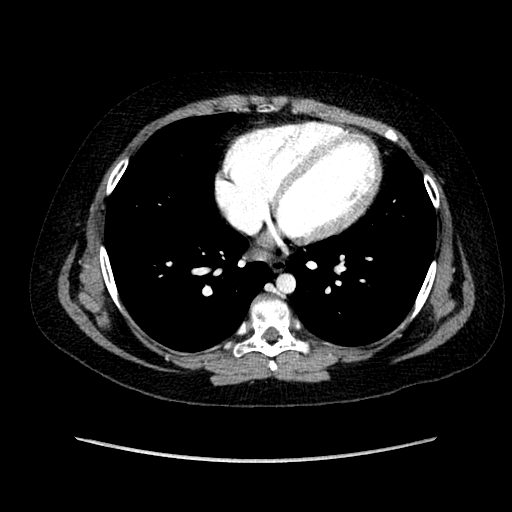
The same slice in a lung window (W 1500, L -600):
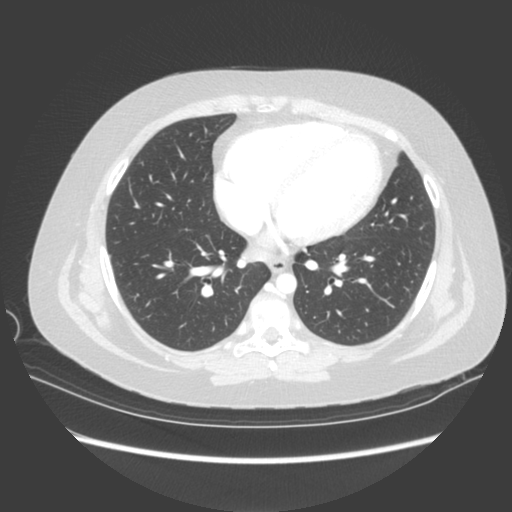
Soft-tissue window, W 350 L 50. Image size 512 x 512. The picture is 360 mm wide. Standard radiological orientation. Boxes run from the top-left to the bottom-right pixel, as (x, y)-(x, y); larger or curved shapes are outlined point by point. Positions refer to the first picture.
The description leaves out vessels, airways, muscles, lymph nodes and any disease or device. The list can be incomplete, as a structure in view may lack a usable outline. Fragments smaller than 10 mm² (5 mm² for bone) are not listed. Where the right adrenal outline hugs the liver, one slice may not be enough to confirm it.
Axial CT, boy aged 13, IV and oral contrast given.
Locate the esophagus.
At (269, 259)-(286, 271).
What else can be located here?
- Right lung: outline (229, 113) (237, 118) (213, 144) (213, 201) (219, 218) (247, 241) (236, 265) (242, 268) (249, 262) (262, 262) (271, 271) (271, 276) (250, 301) (241, 322) (230, 335) (210, 347) (182, 351) (150, 336) (126, 307) (106, 249) (106, 210) (110, 196) (130, 162) (159, 130) (186, 118) with a hole (169, 259) (174, 263) (170, 268) (164, 264) with a hole (200, 265) (223, 267) (224, 278) (210, 274) (192, 276) (189, 271) with a hole (205, 283) (214, 292) (207, 297) (201, 294)
- Heart: outline (294, 121) (330, 122) (350, 126) (369, 136) (379, 151) (381, 182) (368, 208) (347, 227) (303, 245) (281, 245) (268, 250) (252, 243) (223, 216) (215, 192) (216, 170) (225, 149) (240, 133) (259, 126)
- Spinal canal: (263, 326)-(280, 343)
- Left lung: outline (400, 151) (419, 171) (433, 207) (435, 245) (431, 260) (411, 306) (388, 333) (361, 345) (334, 343) (313, 333) (294, 308) (294, 255) (299, 250) (305, 252) (312, 244) (338, 236) (360, 220) (376, 202) with a hole (341, 253) (346, 256) (348, 268) (337, 276) (331, 267) with a hole (309, 259) (317, 263) (315, 270) (304, 265) with a hole (327, 285) (332, 288) (329, 294) (323, 292)
- Bones: outline (102, 248) (104, 249) (107, 255) (111, 269) (113, 281) (115, 284) (115, 295) (118, 306) (108, 290) (102, 273) (102, 268) (100, 264) (100, 250); outline (124, 160) (127, 161) (125, 168) (114, 187) (108, 192) (107, 184) (110, 175) (116, 166); outline (275, 301) (284, 304) (287, 309) (289, 323) (287, 330) (290, 335) (297, 342) (299, 341) (306, 344) (307, 349) (305, 351) (286, 349) (271, 356) (253, 349) (241, 355) (235, 355) (235, 346) (249, 340) (255, 333) (252, 314) (253, 308) (259, 303) with a hole (270, 325) (274, 326) (283, 336) (272, 346) (260, 338) (264, 330); (240, 324)-(245, 332); (269, 362)-(276, 369); (386, 130)-(396, 139); outline (432, 263) (435, 263) (435, 273) (431, 287) (423, 304) (419, 310) (414, 314) (416, 308) (416, 299); outline (425, 176) (428, 176) (432, 180) (438, 191) (438, 204) (436, 206) (434, 205) (427, 192) (425, 186) (426, 185) (424, 182)
- Skin surface: outline (215, 70) (327, 70) (370, 76) (411, 92) (441, 117) (462, 147) (481, 186) (501, 261) (505, 296) (501, 325) (492, 346) (478, 362) (438, 381) (347, 403) (293, 407) (192, 405) (158, 399) (119, 385) (61, 351) (43, 334) (30, 305) (30, 269) (44, 218) (76, 151) (96, 123) (137, 90) (172, 76)